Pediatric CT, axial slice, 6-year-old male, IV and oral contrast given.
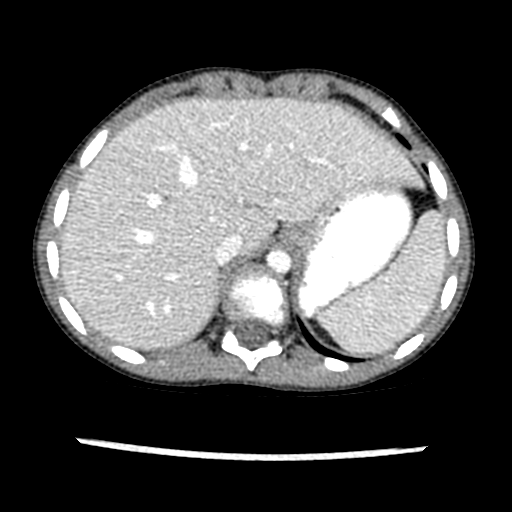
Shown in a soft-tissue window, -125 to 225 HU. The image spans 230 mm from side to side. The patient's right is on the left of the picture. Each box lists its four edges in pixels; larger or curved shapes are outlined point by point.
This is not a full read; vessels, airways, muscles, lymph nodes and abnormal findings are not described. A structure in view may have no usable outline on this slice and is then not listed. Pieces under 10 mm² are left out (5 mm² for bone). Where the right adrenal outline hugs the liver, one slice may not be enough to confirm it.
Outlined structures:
Vertebral canal: left=236, top=320, right=268, bottom=345
Left lung: outline (304, 331) (306, 331) (321, 346) (336, 355) (326, 354) (313, 347) (308, 341)
Liver: outline (272, 97) (322, 101) (354, 114) (409, 160) (425, 188) (381, 181) (357, 183) (331, 195) (311, 218) (281, 219) (259, 252) (237, 255) (220, 268) (213, 311) (203, 328) (185, 343) (143, 350) (114, 341) (96, 330) (73, 305) (61, 273) (61, 240) (66, 214) (76, 189) (96, 157) (126, 126) (162, 104) (183, 98); area 105.5 cm²
Spleen: outline (431, 209) (437, 210) (443, 221) (445, 253) (439, 288) (430, 310) (408, 335) (381, 352) (356, 353) (340, 347) (316, 318) (385, 272) (405, 246) (419, 218); area 18.2 cm²
Stomach: outline (374, 184) (391, 185) (407, 195) (412, 209) (409, 232) (383, 269) (307, 318) (297, 301) (303, 254) (293, 243) (280, 239) (280, 229) (289, 222) (313, 220) (328, 202) (350, 188); area 21.1 cm²
Bone: left=46, top=241, right=58, bottom=277; left=53, top=189, right=69, bottom=226; left=59, top=297, right=85, bottom=333; left=80, top=130, right=107, bottom=167; left=112, top=345, right=144, bottom=364; outline (229, 331) (237, 340) (237, 344) (239, 346) (250, 351) (266, 347) (272, 341) (277, 342) (277, 344) (281, 348) (281, 351) (276, 355) (263, 357) (257, 362) (253, 369) (250, 370) (248, 369) (246, 363) (239, 356) (226, 351) (222, 347) (223, 339) (227, 332); left=232, top=276, right=282, bottom=322; left=325, top=358, right=348, bottom=371; left=382, top=108, right=399, bottom=126; left=394, top=334, right=423, bottom=358; left=428, top=161, right=447, bottom=198; left=441, top=276, right=456, bottom=309; left=447, top=218, right=459, bottom=255
Body surface (skin): outline (214, 66) (258, 70) (317, 68) (365, 81) (394, 99) (445, 160) (461, 190) (471, 221) (473, 274) (465, 299) (449, 327) (410, 365) (374, 383) (324, 394) (250, 386) (155, 385) (124, 376) (91, 357) (64, 333) (50, 314) (36, 282) (32, 246) (42, 204) (62, 165) (81, 140) (137, 90) (178, 72)